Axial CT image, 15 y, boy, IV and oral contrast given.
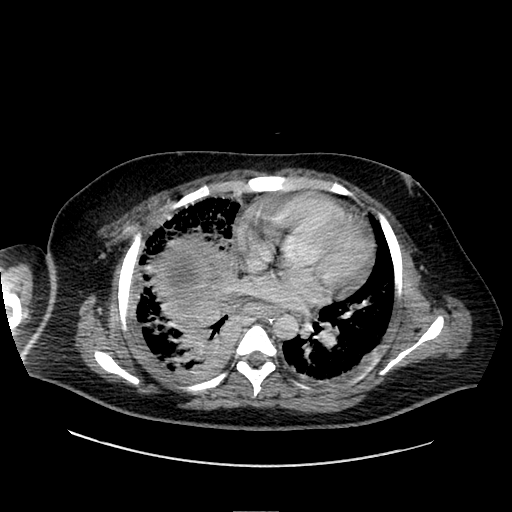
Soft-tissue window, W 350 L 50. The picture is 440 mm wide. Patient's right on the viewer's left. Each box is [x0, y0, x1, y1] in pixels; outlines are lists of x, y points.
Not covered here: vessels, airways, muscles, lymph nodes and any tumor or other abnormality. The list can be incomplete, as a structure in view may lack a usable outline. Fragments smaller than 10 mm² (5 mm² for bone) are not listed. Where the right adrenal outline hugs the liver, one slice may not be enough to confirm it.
Structures:
[{"structure": "right lung", "location": ["[145, 330, 169, 353]", "outline 210,198 220,198 222,200 228,200 230,202 235,203 238,207 232,220 228,221 219,213 212,217 212,214 210,213 209,216 206,217 206,219 201,219 195,225 181,228 177,226 177,223 174,219 177,215 187,210 191,206"]},
{"structure": "liver", "location": ["outline 181,241 193,242 203,247 211,258 213,271 209,289 200,299 190,303 175,304 166,300 158,290 155,280 155,265 168,246"]},
{"structure": "heart", "location": ["outline 284,191 326,194 353,205 367,218 373,237 373,264 366,279 345,297 303,312 285,309 247,293 241,285 237,240 240,216 254,199"]},
{"structure": "vertebral canal", "location": ["[248, 351, 264, 364]"]},
{"structure": "esophagus", "location": ["[261, 315, 275, 328]"]},
{"structure": "left lung", "location": ["outline 373,221 381,228 393,269 393,301 387,327 376,345 349,369 322,378 301,372 286,360 282,346 286,341 299,337 303,341 303,357 309,361 316,346 330,350 338,344 339,328 329,321 321,320 320,311 330,304 345,300 368,279 376,261 378,245 with a hole 363,299 370,303 347,319 339,317 349,304"]},
{"structure": "bone", "location": ["outline 97,351 108,355 120,368 136,378 138,380 137,383 134,383 119,374 109,372 104,369 95,358 94,354", "outline 138,235 139,247 130,280 124,328 124,324 120,317 118,303 119,275 124,258 133,244 136,236", "outline 204,186 208,189 208,193 206,195 203,195 186,204 174,207 185,196 199,190", "outline 222,374 224,376 216,385 212,387 198,390 190,389 191,386 206,382", "[236, 326, 275, 355]", "outline 241,361 245,362 253,370 259,370 266,362 271,362 275,367 261,381 259,385 260,389 255,395 252,383 237,368 237,364", "[249, 176, 284, 191]", "[331, 184, 348, 194]", "outline 380,216 382,216 388,223 399,246 402,262 402,277 400,291 398,290 398,286 396,283 394,263 392,260 386,236 382,228", "outline 439,316 443,319 443,325 439,333 435,337 423,341 407,353 387,371 384,373 380,373 401,352 413,346"]},
{"structure": "body surface (skin)", "location": ["outline 182,150 347,154 385,164 415,179 441,210 499,309 499,333 477,382 468,389 401,415 358,427 231,431 131,417 32,376 22,360 8,322 1,293 0,249 16,244 45,244 62,206 109,169 139,156"]}]